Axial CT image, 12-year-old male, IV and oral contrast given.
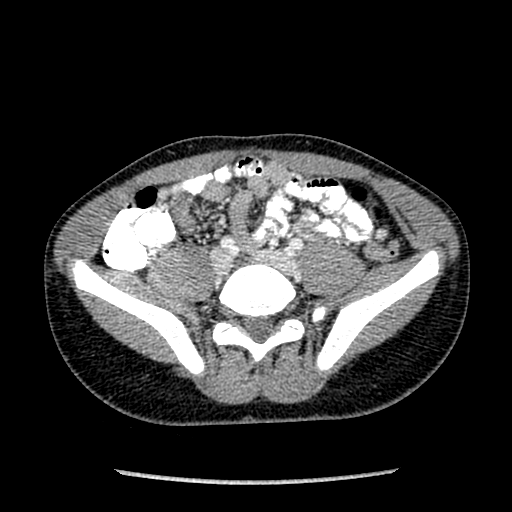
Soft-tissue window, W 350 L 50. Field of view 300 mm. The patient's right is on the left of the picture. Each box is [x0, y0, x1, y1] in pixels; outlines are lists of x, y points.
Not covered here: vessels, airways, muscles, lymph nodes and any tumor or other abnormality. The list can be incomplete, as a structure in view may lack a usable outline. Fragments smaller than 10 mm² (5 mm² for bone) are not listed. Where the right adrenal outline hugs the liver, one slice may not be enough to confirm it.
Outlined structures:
| Label | Position |
|---|---|
| Small bowel | outline 248,155 278,162 308,178 337,180 353,199 364,205 372,220 382,227 381,232 353,246 330,238 307,241 293,231 295,222 303,221 296,216 279,241 244,251 238,248 232,234 228,204 198,198 191,203 196,224 191,233 152,250 138,238 136,221 158,203 164,186 199,176 |
| Large bowel | outline 145,185 156,185 159,188 157,202 151,209 136,217 132,225 132,232 146,249 147,263 142,270 137,271 113,269 105,263 103,258 103,238 118,212 129,201 134,192; outline 358,184 366,185 373,192 382,212 382,216 378,221 371,216 370,211 365,203 358,201 351,195 350,188; outline 393,238 396,239 399,244 397,256 393,260 386,263 382,263 370,261 364,257 362,247 367,242 375,240 382,244 385,244 |
| Bone | outline 78,261 83,262 110,285 175,316 183,325 203,363 203,368 198,373 192,372 179,360 166,339 146,321 79,288 74,278 74,268; outline 287,320 297,320 301,323 303,326 303,332 301,336 298,339 285,341 273,346 260,359 257,360 247,348 233,343 221,344 216,342 213,337 213,332 216,325 219,323 226,323 236,328 243,335 254,342 260,344 277,334; outline 255,264 273,268 293,287 294,296 278,311 266,315 250,315 235,311 220,300 220,294 231,275 240,268; [314, 308, 324, 319]; outline 429,252 434,252 437,255 438,269 436,274 375,315 332,365 321,369 318,366 318,357 341,310 394,283 |
| Body surface (skin) | outline 278,133 320,136 361,150 424,185 453,210 467,240 469,296 465,319 451,351 435,372 409,395 382,410 353,418 176,427 139,421 116,411 77,379 62,358 50,329 44,293 44,256 54,225 90,189 161,146 195,136 |